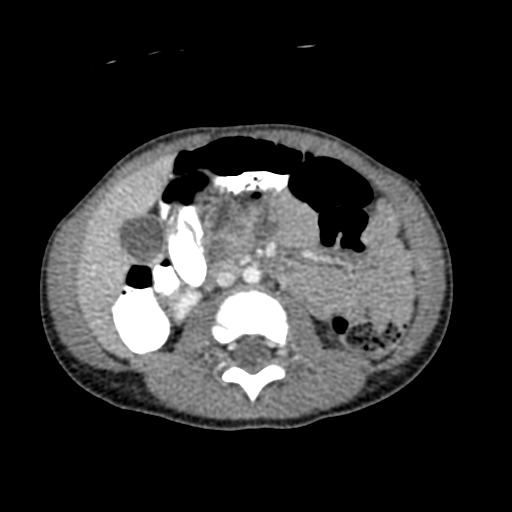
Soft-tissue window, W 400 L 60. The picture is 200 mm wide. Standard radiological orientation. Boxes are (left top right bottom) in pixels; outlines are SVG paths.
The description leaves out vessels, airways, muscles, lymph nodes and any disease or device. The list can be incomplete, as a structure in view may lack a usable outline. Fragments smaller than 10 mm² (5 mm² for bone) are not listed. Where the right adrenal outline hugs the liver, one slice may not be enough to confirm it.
Axial CT, male under 2 years old, with intravenous and oral contrast.
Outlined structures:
- Liver: outline M170 154L173 156L169 170L156 198L144 212L126 216L116 232L117 245L127 268L112 299L110 317L119 340L132 354L117 356L93 335L76 294L75 277L84 235L96 206L116 183Z
- Gallbladder: outline M141 216H151L155 218L161 224L164 231L163 251L151 262H145L130 257L124 253L120 244V230L122 224L127 220Z
- Small bowel: outline M270 189L276 194L285 190L316 217L341 206L366 211L380 199L387 200L400 223L396 237L409 253L415 285L411 318L390 310L353 307H338L324 319L318 318L285 294L286 269L274 239L242 255L235 269H222L215 278L214 288L204 291L210 260L200 210L216 196L238 198L250 192H267Z
- Large bowel: outline M231 133L282 140L310 149L315 156H333L369 180L374 190L373 201L365 208L343 203L317 214L285 187L279 191L272 186L209 196L198 210L207 257L205 278L196 287L182 281L169 295L152 292L169 320L170 332L161 347L135 353L120 336L112 318V307L130 265L150 266L167 250L168 235L160 219L157 202L170 176L174 157L183 148Z; outline M339 310L386 312L404 318L410 324L404 338L394 349L385 354L370 357L352 351L332 334L329 319Z
- Right kidney: (171 289 200 321)
- Bone: outline M251 290L266 294L281 306L288 327L283 345L273 342L260 333H243L225 343L214 337L212 329L219 324L217 314L224 301L236 293Z; outline M272 364L279 366L284 371V376L266 383L253 400L238 383L232 381L226 382L222 379V375L224 372L231 367L240 368L249 374H256L265 367Z
- Body surface (skin): outline M272 125L301 126L331 135L404 174L423 192L443 230L453 278L447 328L432 358L408 384L377 403L291 428L215 430L193 427L118 407L85 390L56 359L41 318V264L56 226L117 161L149 140L182 130L236 133Z